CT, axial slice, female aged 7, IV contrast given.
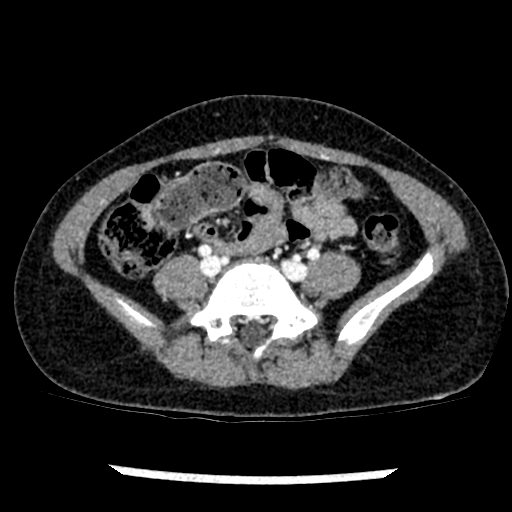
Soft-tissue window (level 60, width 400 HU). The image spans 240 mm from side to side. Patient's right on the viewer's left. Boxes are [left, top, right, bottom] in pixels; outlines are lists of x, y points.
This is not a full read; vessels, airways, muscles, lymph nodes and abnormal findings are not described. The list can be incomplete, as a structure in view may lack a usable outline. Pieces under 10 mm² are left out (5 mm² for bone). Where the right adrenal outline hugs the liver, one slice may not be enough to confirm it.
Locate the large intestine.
Outline 144,172 160,174 168,179 150,212 177,236 177,244 173,253 161,265 140,279 133,280 120,274 106,259 100,249 98,230 109,211 127,199 131,185; [200, 224, 217, 242]; [362, 211, 401, 265].
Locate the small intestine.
Outline 258,147 279,147 298,152 321,171 329,167 349,169 368,188 363,199 347,197 343,201 358,228 357,233 327,241 310,239 304,243 283,243 255,255 234,256 218,253 212,247 218,239 228,239 232,235 240,218 240,205 206,215 180,231 173,230 155,217 152,211 154,204 176,178 210,160 238,165 248,149.
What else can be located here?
Bones: outline 118,300 121,300 127,304 152,324 146,325 138,322 126,312 123,306 117,301; outline 243,263 271,266 299,302 315,315 316,323 293,338 271,339 273,326 278,320 274,315 261,314 258,318 250,319 245,314 235,314 229,318 231,333 214,341 210,340 206,328 194,325 191,319 208,304 224,276; [254, 345, 265, 357]; outline 428,253 432,257 432,272 427,277 414,284 386,304 378,313 363,337 350,344 345,339 338,339 344,326 359,310 403,281
Skin surface: outline 242,94 309,98 350,110 417,151 451,177 469,197 510,274 510,301 495,343 481,373 469,386 431,402 306,417 225,417 138,409 95,401 58,386 36,365 16,322 14,283 26,242 52,196 84,166 168,114 205,100